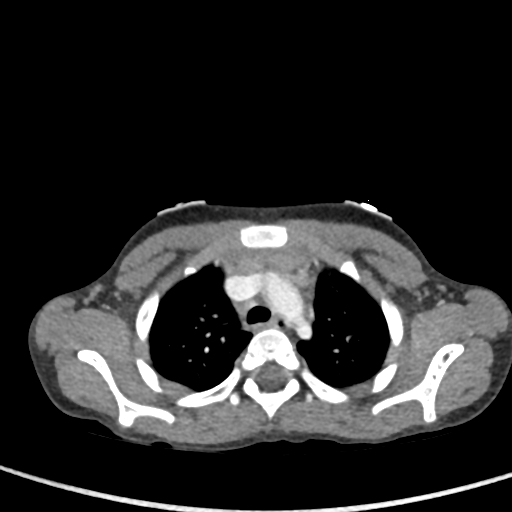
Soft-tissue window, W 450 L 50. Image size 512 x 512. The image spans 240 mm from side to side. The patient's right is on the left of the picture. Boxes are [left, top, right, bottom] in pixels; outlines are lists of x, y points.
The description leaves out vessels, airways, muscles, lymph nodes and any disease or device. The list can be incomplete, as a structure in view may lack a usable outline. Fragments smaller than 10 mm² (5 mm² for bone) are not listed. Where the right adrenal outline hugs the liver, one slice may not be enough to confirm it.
Pediatric CT, axial slice, female aged 3, with contrast.
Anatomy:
- Vertebral canal: [257, 362, 286, 391]
- Right lung: outline 207,265 221,271 223,291 240,327 250,337 223,380 207,389 195,390 157,371 150,354 149,335 165,294; area 18.8 cm²
- Left lung: outline 335,272 349,278 374,301 383,315 388,335 387,348 377,370 361,381 341,386 317,376 298,350 300,342 309,341 314,335 318,281 322,275 330,276; area 15.4 cm²
- Thymus: [237, 251, 300, 274]; area 2.5 cm²
- Esophagus: [252, 315, 286, 332]
- Bone: outline 84,349 95,351 104,359 116,387 126,399 140,405 164,410 173,416 173,421 169,423 159,417 151,415 138,415 128,426 120,423 118,403 108,383 92,365 82,361 77,355 79,351; outline 156,294 158,298 157,307 147,334 145,338 142,340 138,335 136,329 138,313 143,304; [136, 359, 161, 391]; outline 235,369 239,371 239,377 229,394 223,399 202,406 183,406 178,404 178,401 180,399 188,395 203,392 217,386 223,382; [240, 226, 287, 247]; [242, 329, 298, 369]; outline 248,378 252,379 260,393 267,394 280,392 286,387 286,385 292,379 297,381 298,389 294,394 285,400 271,416 269,416 263,407 244,390 244,384; outline 304,371 308,372 313,377 324,384 341,392 346,396 346,398 343,401 336,403 320,398 303,377 302,374; [340, 261, 359, 279]; outline 448,344 460,344 463,346 463,351 446,368 440,380 434,398 435,418 433,420 426,421 424,419 423,406 417,399 410,399 392,404 375,414 372,412 373,407 378,403 406,392 418,385 423,380 432,358 437,351; [373, 364, 396, 392]; outline 382,300 385,300 389,304 394,306 400,316 402,325 402,336 397,345 393,343 388,323 382,309
- Body surface (skin): outline 194,202 233,206 355,202 382,212 443,274 486,288 510,303 510,379 472,419 383,445 310,440 303,443 271,442 221,453 204,453 125,441 95,423 65,413 44,390 32,362 28,336 34,317 53,298 97,278 151,218